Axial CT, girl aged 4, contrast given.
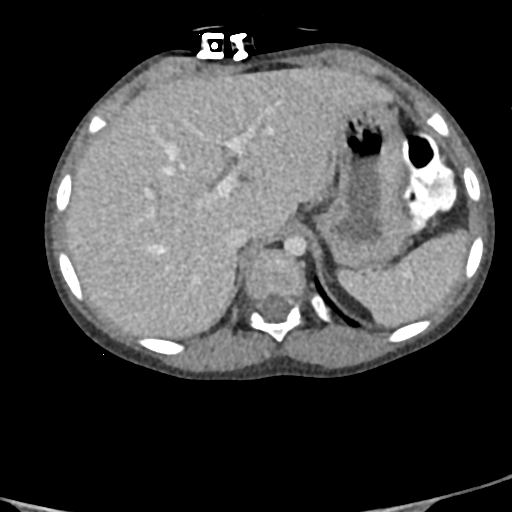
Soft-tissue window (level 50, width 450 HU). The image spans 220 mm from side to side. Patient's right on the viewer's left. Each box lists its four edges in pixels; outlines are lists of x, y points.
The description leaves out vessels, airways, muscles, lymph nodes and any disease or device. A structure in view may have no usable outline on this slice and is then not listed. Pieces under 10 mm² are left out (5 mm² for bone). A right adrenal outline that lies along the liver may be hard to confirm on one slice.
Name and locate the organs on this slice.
The spinal canal is at left=260, top=293, right=288, bottom=322. Liver: outline (298, 68) (330, 69) (371, 78) (389, 89) (390, 101) (350, 111) (337, 128) (327, 179) (321, 192) (301, 201) (295, 213) (276, 232) (265, 237) (253, 237) (240, 247) (227, 306) (214, 324) (191, 335) (167, 338) (134, 335) (115, 325) (97, 310) (86, 295) (67, 240) (66, 224) (74, 176) (86, 145) (126, 102) (153, 86) (186, 79). Spleen: outline (457, 230) (464, 231) (468, 238) (457, 282) (434, 310) (413, 321) (394, 326) (379, 325) (371, 310) (353, 297) (338, 277) (339, 269) (359, 272) (386, 270) (426, 242). The stomach is at outline (374, 106) (389, 106) (403, 133) (400, 146) (408, 182) (402, 197) (410, 215) (410, 232) (405, 248) (391, 262) (375, 268) (352, 268) (335, 261) (312, 216) (325, 212) (338, 191) (338, 133) (342, 122) (351, 112). Large intestine at outline (412, 131) (423, 132) (438, 143) (440, 159) (454, 173) (456, 181) (456, 196) (452, 208) (449, 211) (437, 211) (422, 232) (415, 236) (411, 235) (412, 214) (404, 197) (404, 192) (411, 182) (411, 174) (402, 148) (405, 136). Left adrenal gland: left=325, top=267, right=335, bottom=283. Skeleton at left=56, top=175, right=71, bottom=209; left=59, top=254, right=81, bottom=298; left=89, top=116, right=105, bottom=132; left=140, top=339, right=182, bottom=354; outline (295, 307) (297, 307) (298, 309) (299, 322) (289, 329) (280, 340) (278, 340) (269, 332) (255, 328) (252, 325) (251, 317) (254, 313) (259, 315) (265, 323) (278, 324) (285, 322) (287, 320) (288, 315); left=312, top=296, right=327, bottom=319; left=390, top=321, right=428, bottom=341; left=427, top=113, right=447, bottom=135; left=464, top=168, right=479, bottom=199; left=466, top=238, right=482, bottom=276. Outer skin contour at outline (316, 42) (359, 46) (393, 62) (418, 80) (447, 109) (471, 143) (487, 177) (495, 218) (491, 262) (473, 304) (454, 326) (432, 343) (382, 365) (339, 377) (279, 375) (233, 381) (188, 379) (149, 369) (99, 345) (80, 328) (64, 306) (50, 274) (44, 243) (44, 214) (50, 182) (78, 123) (129, 70) (161, 52) (186, 48) (199, 58) (242, 60).